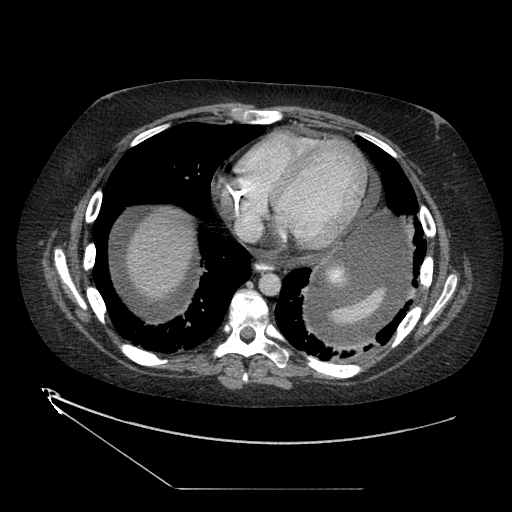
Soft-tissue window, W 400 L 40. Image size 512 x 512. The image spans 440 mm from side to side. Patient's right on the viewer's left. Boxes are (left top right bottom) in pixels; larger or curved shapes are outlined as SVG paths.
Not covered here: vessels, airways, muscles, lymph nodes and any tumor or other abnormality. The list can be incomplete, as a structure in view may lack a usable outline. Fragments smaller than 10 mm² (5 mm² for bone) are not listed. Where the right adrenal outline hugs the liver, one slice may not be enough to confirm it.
Axial CT, 16-year-old male, with intravenous and oral contrast.
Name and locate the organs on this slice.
[{"structure": "right lung", "location": ["outline M186 122L218 126L259 125L264 129L225 158L213 172L209 182L211 218L200 217L184 206L168 201L132 203L123 207L109 228L107 271L113 291L133 316L144 326L153 328L180 317L185 321L184 328L192 325L186 313L200 287V279L208 271L207 257L200 249L203 231L213 238L239 244L249 255L250 275L233 292L217 328L188 349L182 343H176V349L167 352L136 344L123 337L114 326L94 280V224L100 213L104 189L120 159L141 142Z"], "area": "about 119.8 cm² on this slice"},
{"structure": "liver", "location": ["outline M163 207H176L191 216L194 240L187 268L178 285L165 297L151 299L143 295L130 279L126 250L138 224Z"], "area": "about 35.8 cm² on this slice"},
{"structure": "heart", "location": ["outline M280 127L314 138L344 137L353 142L365 158L368 179L361 202L341 233L324 247L305 249L288 241L245 242L237 237L230 223L224 203V186L230 170L255 142Z"], "area": "about 100.9 cm² on this slice"},
{"structure": "spinal canal", "location": ["(240 326 254 339)"]},
{"structure": "esophagus", "location": ["(253 262 274 271)"], "area": "about 1.2 cm² on this slice"},
{"structure": "left lung", "location": ["outline M299 268H306L309 270L307 282L299 289L297 295V297L301 299V312L299 315L307 335H311L323 345V351L326 353L325 355H322L323 352L321 350L315 353H309L303 347L299 349L295 347L285 337L276 322L275 311L280 299L282 283L293 270Z", "outline M359 138H362L380 148L399 165L415 195L417 210L414 213L398 214L388 206L386 190L382 182V172L367 151L359 143Z", "outline M400 312L403 313L401 320L397 324L389 338L384 343H381L376 337L378 333L392 323Z", "(414 226 425 265)"], "area": "about 32.5 cm² on this slice"},
{"structure": "stomach", "location": ["(323 263 346 283)"], "area": "about 2.9 cm² on this slice"},
{"structure": "spleen", "location": ["outline M378 286L384 287L386 289V293L380 305L369 314L356 321L348 323H337L328 318L327 312L330 310L355 304L368 296Z"], "area": "about 7.5 cm² on this slice"},
{"structure": "skeleton", "location": ["outline M57 249L63 253L69 277L75 289L85 303L86 307L84 309L78 303L71 290L63 281L58 272L54 258L55 251Z", "(84 244 95 269)", "(86 192 101 221)", "outline M88 288H94L103 300L105 310L103 313L102 322L96 315L88 300Z", "outline M127 344L149 352L159 360H166V362L157 365H142L137 363L123 352L122 347Z", "outline M164 125H166V127L163 129L146 137L134 145L131 144L133 140L142 132Z", "outline M246 292H254L265 302L269 314L268 323L281 337L271 336L265 330L263 334L286 356L285 366L282 368L275 365L270 358L262 353L248 356L233 352L216 357L213 355L232 333L231 326L227 331L225 327L230 325V311L234 296L237 293Z with a hole M245 325H250L256 332L255 338L248 344L239 338V331Z", "(239 110 281 123)", "outline M310 357L321 362L342 365H355L359 368V370L352 376L343 378L322 374L309 365Z", "outline M360 132L373 136L378 140L382 141L388 145L396 154L394 156L390 154L373 141L361 135L359 133Z", "outline M415 307H418L421 310L415 325L399 343L392 346L397 335L398 326L406 315Z", "(419 206 435 236)", "(419 257 433 286)", "outline M451 275H453L456 278L455 287L451 295L431 319L426 324H424V320L441 296L444 290L446 280Z"]},
{"structure": "outer skin contour", "location": ["outline M185 78L315 84L373 92L431 110L455 129L489 191L503 239V263L495 308L479 345L460 369L406 395L370 403L222 407L126 391L73 369L50 350L30 319L18 277L16 237L26 199L59 141L92 103L124 88Z"]}]